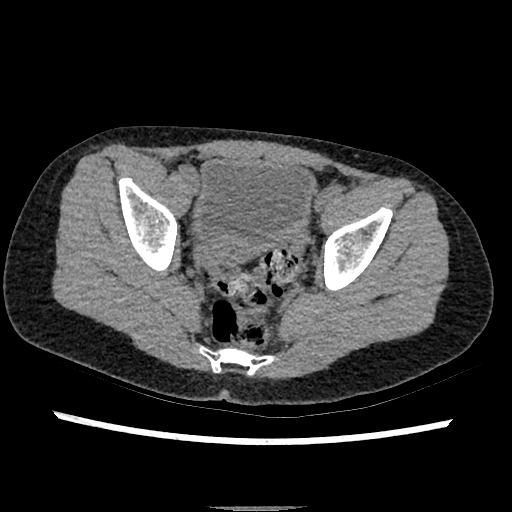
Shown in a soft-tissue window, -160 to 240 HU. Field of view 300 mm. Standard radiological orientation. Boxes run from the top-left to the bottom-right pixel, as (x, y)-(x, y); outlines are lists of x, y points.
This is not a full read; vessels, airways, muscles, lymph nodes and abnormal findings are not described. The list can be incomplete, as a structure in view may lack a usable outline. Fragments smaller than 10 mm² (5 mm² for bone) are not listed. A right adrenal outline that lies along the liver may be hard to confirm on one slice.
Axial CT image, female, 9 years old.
Outlined structures:
Urinary bladder at outline (212, 159) (275, 163) (308, 171) (313, 177) (314, 187) (307, 220) (301, 231) (289, 239) (245, 254) (201, 240) (194, 228) (194, 217) (202, 189) (201, 168). Large intestine: outline (297, 238) (304, 245) (299, 270) (284, 288) (281, 298) (269, 304) (247, 304) (240, 298) (223, 295) (213, 286) (206, 273) (204, 252) (208, 248) (230, 254) (241, 271) (250, 273) (266, 252) (284, 246). The rectum is at (211, 297)-(268, 348). The bones are at outline (122, 178) (130, 178) (145, 194) (164, 206) (176, 222) (176, 237) (172, 256) (167, 267) (162, 270) (156, 270) (147, 264) (132, 244) (120, 201) (119, 181); outline (201, 347) (214, 352) (217, 350) (231, 348) (241, 350) (256, 358) (259, 358) (261, 356) (271, 356) (273, 359) (270, 362) (261, 365) (251, 374) (248, 373) (250, 368) (248, 365) (243, 365) (231, 361) (221, 361) (219, 363) (219, 371) (214, 371) (209, 359) (200, 352); outline (382, 207) (389, 209) (392, 215) (384, 237) (369, 263) (347, 285) (336, 290) (328, 288) (324, 279) (324, 249) (328, 238) (340, 228) (359, 221). Skin surface at outline (126, 126) (232, 128) (303, 136) (392, 156) (416, 167) (461, 206) (479, 236) (493, 285) (492, 307) (485, 326) (461, 354) (415, 379) (391, 389) (335, 403) (301, 406) (247, 407) (169, 397) (119, 381) (31, 345) (14, 328) (1, 298) (1, 266) (20, 212) (40, 175) (59, 155) (89, 137).